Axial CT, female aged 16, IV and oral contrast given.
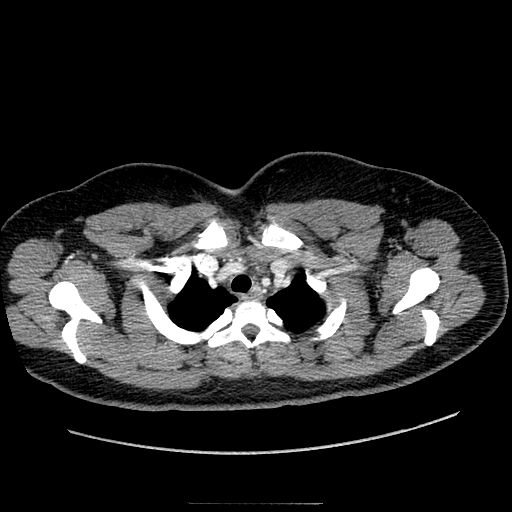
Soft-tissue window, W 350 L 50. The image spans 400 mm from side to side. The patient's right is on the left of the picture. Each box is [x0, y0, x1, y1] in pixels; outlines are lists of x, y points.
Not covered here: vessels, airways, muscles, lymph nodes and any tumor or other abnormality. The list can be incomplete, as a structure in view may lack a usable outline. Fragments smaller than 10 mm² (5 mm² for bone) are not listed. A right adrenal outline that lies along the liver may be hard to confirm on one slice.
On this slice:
Spinal canal: [242, 324, 258, 337]. Right lung: outline 192,277 204,281 211,290 222,288 234,298 214,320 198,331 181,327 170,314 170,307. Left lung: [267, 278, 323, 331]. The esophagus is at [244, 290, 263, 299]. Right breast at [104, 162, 197, 188]. Left breast: [269, 152, 353, 176]. Bones at outline 64,281 74,285 82,301 101,320 100,323 81,317 78,320 75,334 76,343 86,359 81,363 76,360 73,352 64,341 61,333 64,326 74,318 65,310 54,307 49,299 49,293 53,287; outline 141,285 147,288 148,291 160,305 164,313 177,327 195,334 198,337 198,340 194,343 182,344 171,340 161,333 152,323 152,321 146,313 145,297 143,290 140,287; outline 187,268 190,269 190,274 188,278 177,292 172,291 170,289 172,282 181,272; outline 213,221 224,231 227,243 222,246 214,245 207,249 197,247 195,245 199,242 201,237 200,234; outline 252,301 255,301 263,307 266,317 270,309 277,315 281,320 279,324 269,320 268,323 280,332 286,334 289,338 288,341 265,340 248,347 240,339 236,338 222,345 213,347 209,345 209,339 202,334 211,324 223,314 226,309 231,312 233,319 236,316 237,309 242,303 with a hole 246,323 255,323 260,327 260,332 252,342 241,332 241,328; [262, 225, 301, 250]; outline 307,277 319,282 324,282 325,289 321,292 318,292 308,283; outline 342,300 345,303 343,319 337,329 329,337 323,339 321,337 322,334 320,328 325,323 328,316 341,305; outline 422,268 428,268 437,274 439,279 437,288 412,306 407,307 397,313 394,313 393,310 395,306 408,290 410,276 416,270; [422, 310, 439, 345]. Skin surface: outline 302,151 333,152 376,166 412,172 463,198 486,222 503,249 510,290 496,329 463,357 402,387 369,395 266,409 126,409 75,397 30,373 14,338 1,291 1,227 17,210 37,198 66,190 123,164 151,162 178,166 223,186 236,187 270,161.